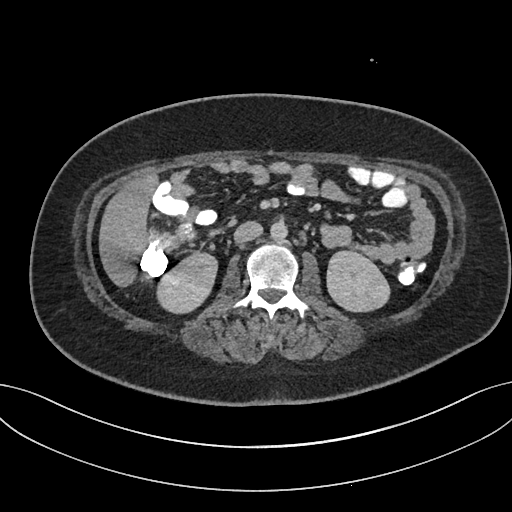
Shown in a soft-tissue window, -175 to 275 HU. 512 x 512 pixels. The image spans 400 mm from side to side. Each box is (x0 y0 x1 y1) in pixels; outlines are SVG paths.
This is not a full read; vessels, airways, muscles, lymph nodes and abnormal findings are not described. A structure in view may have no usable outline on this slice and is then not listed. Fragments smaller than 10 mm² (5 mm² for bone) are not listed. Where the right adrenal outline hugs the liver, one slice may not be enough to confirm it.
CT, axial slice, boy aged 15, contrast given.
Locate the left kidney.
Outline M341 250L352 251L364 256L381 273L389 289L388 299L382 306L369 311L356 312L346 309L332 298L327 288V269L332 256Z.
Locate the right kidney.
Outline M197 253L208 254L217 261L215 278L208 294L196 308L187 313H173L164 309L156 296L162 277L181 261Z.
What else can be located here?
Vertebral canal: (262 289 281 303)
Liver: outline M148 173L157 175V186L149 202L145 222L147 246L139 261L135 263L137 274L134 279L129 284L120 286L112 281L102 262L98 243L100 227L106 206L114 194L130 180Z
Small bowel: outline M228 160L264 166L276 161H286L293 168L303 163H312L315 165L312 175L320 186L325 179L332 180L346 194L360 199L361 202L355 204L316 195L290 194L287 190L292 177L290 174L270 172L268 182L257 185L248 171L221 172L208 165H200L193 168L184 179V183L195 191L186 197V201L190 207L195 205L201 211H214L216 218L206 225L194 224L197 232L195 239L166 252L162 233L173 231L178 226L179 219L154 206L152 200L159 184L188 167Z; outline M349 166L395 174L403 177L408 185L414 184L419 187L420 198L424 199L425 206L434 219L429 252L420 257L404 254L392 263H384L379 258L372 260L355 249L323 245L320 231L322 223L349 227L351 240L361 245L380 246L382 243L412 241L411 221L416 218L410 209V201L398 207L385 206L382 203V196L392 185L375 188L369 184L359 183L348 174Z
Large bowel: (140 226 167 276); (398 256 426 285)
Bone: outline M263 246L282 247L287 249L293 256L297 264V272L292 291L307 306L303 311V316L297 308L291 309L284 306L279 307L271 318L264 307L253 308L250 300L246 305L235 306L248 295L251 289L247 269L248 259Z with a hole M262 288H280L286 290L287 293L276 303L270 304L257 294V291Z
Body surface (skin): outline M227 94H293L380 106L432 124L461 143L487 174L510 237V299L489 334L446 361L397 383L352 397L308 405L221 407L176 401L119 385L69 360L40 326L30 294V253L34 230L55 177L81 146L122 120L177 102Z